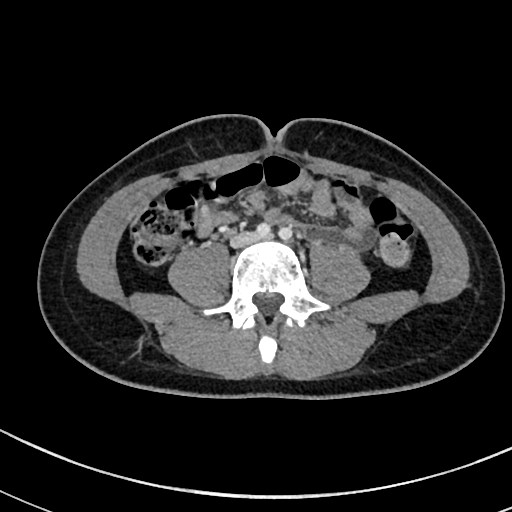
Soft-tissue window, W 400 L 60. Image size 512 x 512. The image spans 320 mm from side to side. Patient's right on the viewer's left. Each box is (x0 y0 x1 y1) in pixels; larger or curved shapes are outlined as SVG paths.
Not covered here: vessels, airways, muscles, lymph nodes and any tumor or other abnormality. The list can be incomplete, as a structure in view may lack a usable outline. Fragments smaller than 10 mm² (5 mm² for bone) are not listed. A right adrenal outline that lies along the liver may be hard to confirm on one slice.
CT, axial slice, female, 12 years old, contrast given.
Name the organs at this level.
Large intestine and small intestine.
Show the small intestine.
Outline M269 154L295 160L313 178L341 177L357 185L375 231L373 246L364 251H352L336 244L308 241L300 228L265 221L264 213L254 210L241 197L217 207L221 211L236 212L235 220L218 225L208 237L199 238L200 209L184 182L213 178Z with a hole M267 187L286 196L309 191L312 212L332 218L335 209L342 206L354 225L345 229L303 222L278 208L266 211L263 190Z.
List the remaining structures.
- Large intestine: outline M174 185L183 186L195 200L198 214L195 237L161 265L154 267L144 265L136 261L132 255L128 227L149 200Z; (369 196 414 269)
- Skeleton: outline M266 241L283 244L294 253L309 294L328 308L312 312L302 326L293 318L292 324L288 325L286 321L289 316L280 311V306L285 301L284 296L278 291L266 289L257 291L251 297L257 308L251 327H234L228 311L206 314L204 310L224 306L231 299L233 269L238 256L246 248Z; (259 336 276 362)
- Outer skin contour: outline M216 114L251 116L271 128H280L301 118L347 122L395 144L447 185L482 222L501 262L505 289L503 310L497 329L485 348L466 366L433 383L404 391L338 399H219L162 393L113 381L72 356L49 330L38 301V264L52 226L84 188L127 154L175 126Z